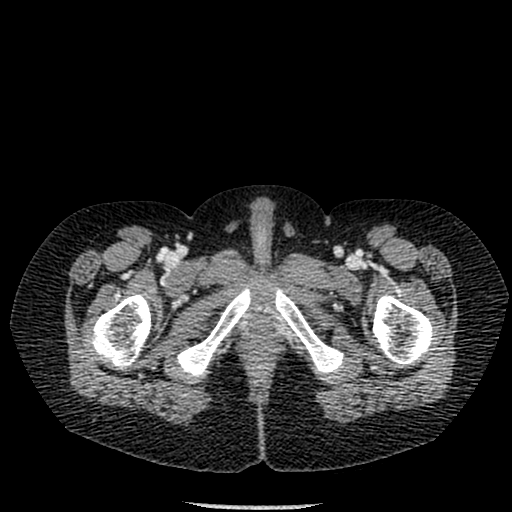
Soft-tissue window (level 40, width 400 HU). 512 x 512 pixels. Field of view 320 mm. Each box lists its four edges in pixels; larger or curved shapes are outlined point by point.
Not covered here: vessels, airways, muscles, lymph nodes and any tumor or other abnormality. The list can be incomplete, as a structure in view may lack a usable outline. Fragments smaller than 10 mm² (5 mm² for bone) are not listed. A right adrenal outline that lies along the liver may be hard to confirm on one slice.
CT, axial slice, 11 y, boy, IV contrast given.
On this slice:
Rectum: outline (256, 337) (267, 337) (269, 339) (267, 354) (263, 357) (258, 357) (255, 354) (253, 342); about 1.2 cm² on this slice. Prostate at outline (258, 313) (264, 313) (268, 315) (271, 319) (272, 326) (270, 330) (265, 333) (259, 333) (253, 330) (251, 327) (251, 320); about 1.4 cm² on this slice. The right proximal femur is at outline (135, 295) (141, 296) (147, 304) (149, 330) (137, 358) (127, 366) (118, 367) (101, 357) (95, 350) (92, 343) (93, 330) (97, 320) (102, 315); about 11.7 cm² on this slice. Left proximal femur at outline (384, 296) (389, 296) (418, 311) (428, 320) (431, 326) (431, 340) (428, 347) (418, 358) (409, 363) (399, 363) (389, 358) (373, 331) (376, 309) (380, 298); about 11.3 cm² on this slice. Other bones at outline (245, 290) (249, 291) (249, 304) (246, 310) (220, 340) (212, 352) (204, 371) (196, 375) (189, 371) (185, 371) (178, 361) (179, 354) (205, 340) (215, 328) (230, 303); outline (279, 290) (293, 303) (319, 340) (328, 347) (342, 354) (341, 363) (334, 370) (321, 371) (317, 368) (305, 344) (282, 316) (276, 306) (276, 293). The outer skin contour is at outline (259, 184) (293, 188) (326, 208) (366, 198) (427, 202) (452, 213) (474, 232) (497, 265) (508, 290) (508, 300) (489, 359) (459, 410) (436, 436) (418, 447) (370, 463) (328, 471) (277, 471) (265, 466) (234, 473) (177, 469) (132, 457) (71, 431) (52, 410) (32, 379) (11, 325) (18, 285) (44, 239) (69, 215) (95, 204) (148, 200) (192, 210) (225, 190).